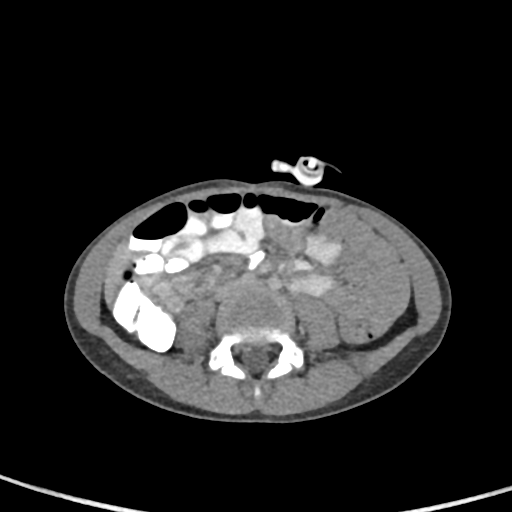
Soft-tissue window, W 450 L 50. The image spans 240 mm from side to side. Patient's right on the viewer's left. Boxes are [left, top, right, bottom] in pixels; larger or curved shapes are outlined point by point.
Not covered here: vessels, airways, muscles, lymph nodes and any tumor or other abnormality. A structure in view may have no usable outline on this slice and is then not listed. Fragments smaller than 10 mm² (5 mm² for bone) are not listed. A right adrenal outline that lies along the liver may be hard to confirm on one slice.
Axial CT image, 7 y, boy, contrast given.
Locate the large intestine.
Outline 147,253 155,253 164,258 180,256 189,264 175,272 139,274 135,277 144,294 175,322 173,341 164,352 150,349 123,328 112,314 122,272 136,256; outline 341,316 378,324 380,327 380,332 375,337 366,341 358,343 347,342 341,337 339,332 338,318; about 10.5 cm² on this slice.
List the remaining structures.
- Liver: outline 123,240 125,240 127,243 129,257 119,273 112,303 111,305 108,305 105,300 106,273 108,265 115,250; about 1.8 cm² on this slice
- Small intestine: outline 246,191 308,200 326,208 346,209 367,223 396,250 407,270 410,293 404,311 382,333 382,327 376,321 337,314 315,296 292,295 277,273 242,270 226,273 207,295 187,303 177,313 155,303 141,287 138,276 174,274 188,268 190,262 181,255 164,256 154,251 131,256 127,239 131,229 170,202 207,194; about 52.9 cm² on this slice
- Skeleton: outline 234,334 245,336 240,341 233,343 230,346 230,352 233,363 244,374 242,378 225,375 221,372 220,367 217,369 212,369 209,365 211,353 221,342 223,337; outline 274,330 278,330 281,334 287,334 288,337 301,351 302,363 299,367 296,367 293,364 291,366 291,369 282,375 277,377 268,377 269,372 278,363 278,359 283,346 276,340 270,340 265,333 261,332 268,331 270,333
- Outer skin contour: outline 285,180 311,189 344,193 380,209 409,229 440,264 450,291 447,326 435,350 407,379 371,401 325,417 286,423 224,422 191,417 148,403 115,384 90,363 68,327 64,297 72,268 96,236 133,210 188,186 205,182 258,185